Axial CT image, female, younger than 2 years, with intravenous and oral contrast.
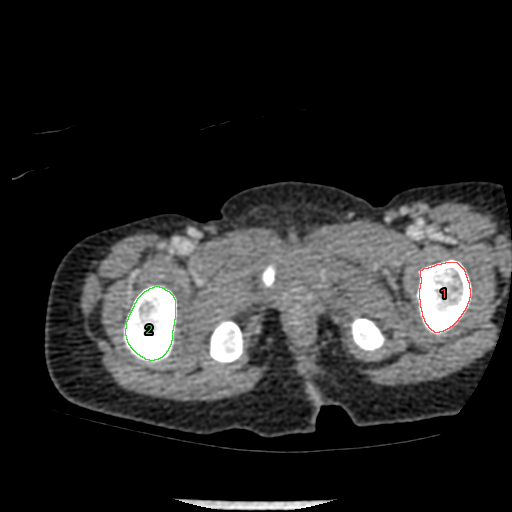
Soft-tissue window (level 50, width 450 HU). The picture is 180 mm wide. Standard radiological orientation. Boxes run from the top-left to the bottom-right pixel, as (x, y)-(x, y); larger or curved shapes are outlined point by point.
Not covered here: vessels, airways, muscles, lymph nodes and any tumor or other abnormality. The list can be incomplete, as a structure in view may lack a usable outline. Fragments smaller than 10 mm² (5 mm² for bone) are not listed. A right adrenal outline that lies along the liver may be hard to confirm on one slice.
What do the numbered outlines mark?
1: left proximal femur
2: right proximal femur
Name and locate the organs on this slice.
Right proximal femur: outline (154, 286) (162, 287) (173, 295) (175, 299) (175, 319) (172, 340) (168, 350) (162, 357) (149, 360) (137, 354) (130, 347) (126, 339) (125, 328) (126, 321) (137, 298) (144, 291)
Left proximal femur: outline (445, 262) (457, 262) (464, 269) (469, 282) (470, 297) (465, 310) (452, 326) (443, 331) (434, 332) (428, 327) (422, 316) (419, 299) (420, 270)
Other bones: (210, 322)-(242, 362); (265, 271)-(272, 283); (352, 319)-(383, 350)
Skin surface: outline (277, 182) (322, 184) (371, 200) (382, 200) (421, 186) (480, 182) (496, 189) (510, 204) (510, 210) (507, 210) (511, 239) (507, 299) (510, 309) (479, 378) (457, 408) (431, 419) (386, 425) (368, 425) (339, 413) (330, 413) (295, 435) (268, 437) (234, 431) (206, 434) (164, 429) (85, 409) (59, 391) (45, 357) (45, 314) (56, 270) (74, 246) (102, 230) (151, 216) (208, 216) (241, 192)